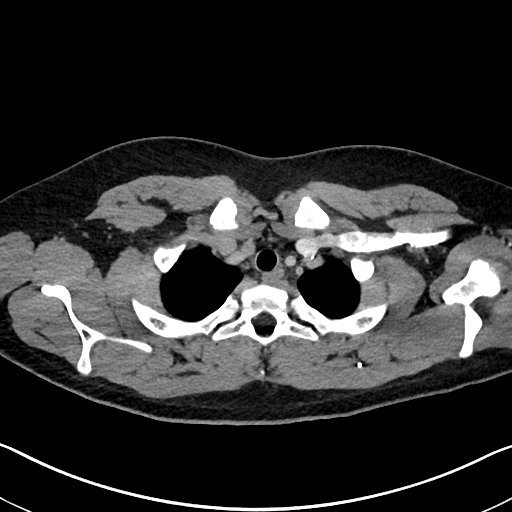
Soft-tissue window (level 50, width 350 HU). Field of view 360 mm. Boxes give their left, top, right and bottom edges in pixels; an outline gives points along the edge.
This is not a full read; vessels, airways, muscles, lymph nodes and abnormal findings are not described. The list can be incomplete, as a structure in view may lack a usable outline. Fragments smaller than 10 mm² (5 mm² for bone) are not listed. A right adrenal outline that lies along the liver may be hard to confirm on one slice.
Transverse CT slice, boy aged 13, with contrast.
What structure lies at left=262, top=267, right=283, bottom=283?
Esophagus.
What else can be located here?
- Vertebral canal: left=252, top=313, right=275, bottom=333
- Right lung: outline (197, 248) (202, 248) (226, 266) (237, 269) (241, 278) (216, 309) (200, 319) (190, 320) (179, 317) (168, 309) (162, 297) (162, 279) (183, 255)
- Left lung: left=298, top=260, right=357, bottom=317
- Bone: outline (44, 285) (62, 285) (70, 295) (71, 310) (73, 314) (85, 326) (97, 332) (103, 332) (107, 336) (146, 344) (149, 346) (150, 350) (146, 351) (129, 343) (121, 343) (108, 339) (98, 339) (89, 348) (88, 357) (90, 362) (90, 370) (86, 373) (79, 370) (78, 362) (82, 354) (83, 347) (82, 337) (71, 320) (66, 305) (58, 297) (48, 296) (44, 294) (41, 290) (42, 286); outline (229, 296) (237, 304) (237, 307) (233, 309) (229, 318) (218, 322) (207, 333) (195, 332) (172, 337) (160, 335) (147, 327) (138, 317) (133, 305) (133, 301) (135, 300) (169, 318) (184, 323) (197, 323) (216, 311); outline (181, 245) (183, 245) (184, 247) (176, 260) (166, 271) (162, 271) (154, 261) (154, 254) (160, 248) (172, 249); left=210, top=197, right=236, bottom=229; outline (261, 285) (283, 290) (287, 297) (282, 310) (291, 321) (310, 329) (315, 325) (303, 319) (292, 304) (300, 296) (308, 306) (331, 321) (341, 320) (372, 307) (384, 305) (385, 308) (381, 318) (372, 327) (355, 334) (330, 330) (321, 332) (316, 339) (282, 334) (267, 343) (240, 333) (214, 339) (213, 336) (217, 331) (241, 316) (245, 308) (242, 300) (243, 292) with a hole (263, 308) (277, 320) (274, 332) (268, 338) (259, 337) (250, 322) (250, 318); left=295, top=196, right=329, bottom=228; left=351, top=259, right=373, bottom=281; outline (476, 260) (487, 263) (490, 270) (499, 281) (499, 290) (492, 296) (479, 295) (469, 303) (469, 306) (481, 320) (481, 326) (473, 338) (471, 352) (468, 355) (461, 356) (460, 351) (464, 343) (465, 334) (465, 306) (460, 302) (447, 304) (443, 298) (443, 294) (447, 289) (461, 281) (467, 275) (470, 265)
- Body surface (skin): outline (155, 136) (206, 140) (270, 157) (356, 144) (392, 146) (426, 154) (509, 185) (511, 372) (446, 393) (345, 417) (279, 425) (208, 425) (160, 421) (103, 405) (1, 357) (0, 199) (101, 150)